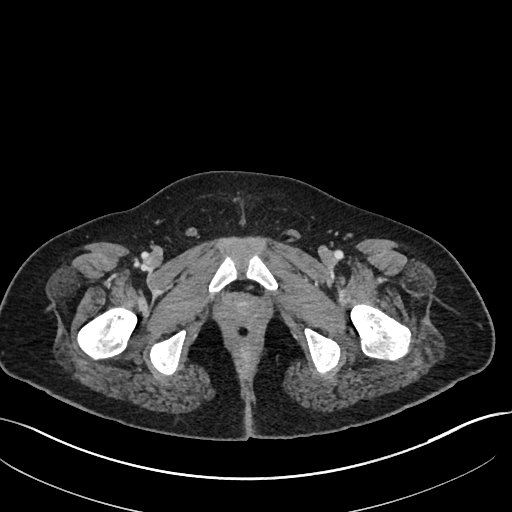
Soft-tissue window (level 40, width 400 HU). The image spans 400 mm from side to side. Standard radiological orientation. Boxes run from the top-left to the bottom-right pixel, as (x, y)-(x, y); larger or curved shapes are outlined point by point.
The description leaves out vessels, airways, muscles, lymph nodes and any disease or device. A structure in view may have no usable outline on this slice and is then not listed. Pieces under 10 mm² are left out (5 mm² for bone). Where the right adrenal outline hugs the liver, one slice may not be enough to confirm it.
Pediatric CT, axial slice, 16-year-old boy, with contrast.
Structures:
- Right proximal femur: (77, 308)-(136, 359); 12.7 cm²
- Left proximal femur: (351, 305)-(410, 359); 13.7 cm²
- Other bones: (150, 330)-(185, 374); outline (226, 258) (229, 258) (232, 261) (233, 266) (235, 268) (236, 276) (234, 279) (228, 282) (219, 290) (211, 292) (208, 289) (209, 285) (216, 272); outline (255, 256) (261, 261) (272, 275) (277, 284) (277, 287) (275, 289) (269, 289) (257, 280) (248, 277) (247, 272) (250, 260); (304, 328)-(339, 372)
- Skin surface: outline (216, 170) (292, 178) (352, 206) (414, 228) (438, 242) (465, 271) (489, 313) (495, 336) (489, 362) (480, 371) (429, 400) (368, 425) (328, 435) (241, 441) (184, 439) (127, 427) (85, 413) (1, 370) (1, 295) (35, 250) (81, 224) (133, 208) (177, 180)